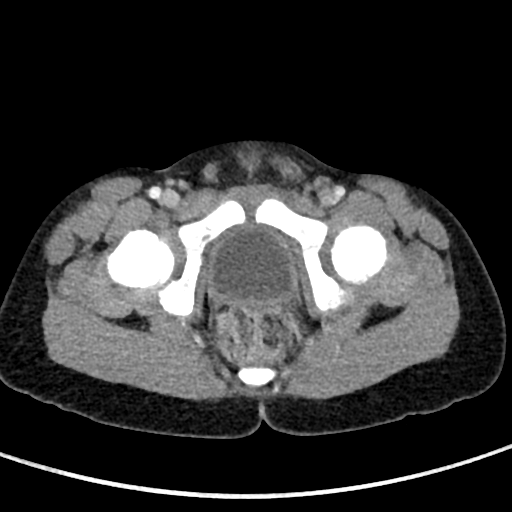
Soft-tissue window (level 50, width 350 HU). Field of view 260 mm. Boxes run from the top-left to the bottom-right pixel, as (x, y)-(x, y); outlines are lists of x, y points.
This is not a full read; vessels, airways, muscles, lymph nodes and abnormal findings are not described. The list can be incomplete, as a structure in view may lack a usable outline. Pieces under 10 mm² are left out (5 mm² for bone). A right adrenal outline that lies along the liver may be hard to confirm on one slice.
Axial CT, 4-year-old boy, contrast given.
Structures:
Head of the right femur: outline (138, 229) (150, 230) (159, 235) (174, 255) (174, 265) (168, 278) (155, 287) (134, 288) (120, 285) (115, 283) (108, 274) (109, 255) (129, 231)
Bladder: outline (254, 223) (273, 228) (289, 245) (297, 276) (295, 293) (282, 301) (265, 304) (211, 298) (207, 291) (207, 270) (212, 245) (231, 227)
Rectum: outline (222, 304) (247, 306) (256, 311) (261, 343) (268, 348) (281, 351) (281, 358) (277, 363) (239, 366) (228, 360) (216, 343) (211, 328) (214, 311)
Large bowel: (258, 299)-(303, 357)
Head of the left femur: outline (356, 225) (369, 226) (379, 231) (386, 243) (386, 256) (382, 267) (370, 278) (358, 284) (352, 283) (340, 276) (332, 261) (332, 247) (336, 236) (343, 229)
Remaining bones: outline (228, 201) (234, 201) (240, 205) (244, 212) (243, 221) (227, 227) (203, 245) (199, 255) (200, 264) (195, 281) (192, 310) (186, 315) (169, 312) (161, 304) (159, 292) (173, 281) (179, 280) (184, 272) (187, 250) (179, 235) (180, 229) (202, 220); (239, 368)-(274, 384); outline (269, 199) (281, 202) (294, 213) (319, 221) (326, 226) (326, 232) (317, 251) (317, 256) (323, 272) (343, 291) (339, 298) (340, 303) (335, 307) (322, 310) (316, 304) (304, 261) (304, 250) (300, 242) (281, 229) (256, 220) (257, 209) (265, 200)
Body surface (skin): outline (240, 135) (285, 140) (339, 168) (397, 174) (425, 188) (454, 214) (487, 269) (509, 331) (509, 347) (503, 367) (490, 387) (475, 397) (440, 411) (360, 431) (299, 437) (280, 433) (263, 420) (258, 429) (246, 437) (203, 441) (115, 429) (1, 385) (1, 292) (32, 231) (52, 203) (72, 186) (104, 170) (122, 166) (165, 166) (211, 142)